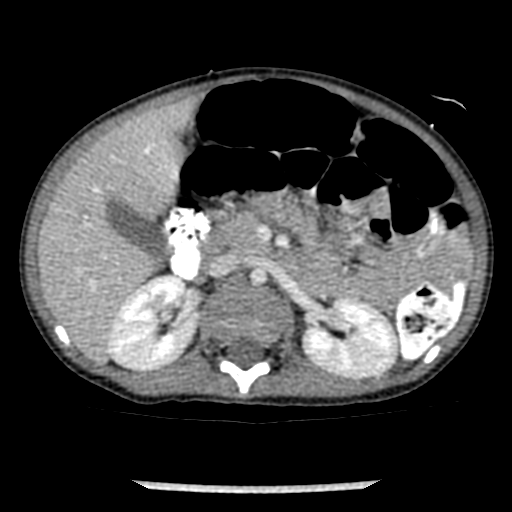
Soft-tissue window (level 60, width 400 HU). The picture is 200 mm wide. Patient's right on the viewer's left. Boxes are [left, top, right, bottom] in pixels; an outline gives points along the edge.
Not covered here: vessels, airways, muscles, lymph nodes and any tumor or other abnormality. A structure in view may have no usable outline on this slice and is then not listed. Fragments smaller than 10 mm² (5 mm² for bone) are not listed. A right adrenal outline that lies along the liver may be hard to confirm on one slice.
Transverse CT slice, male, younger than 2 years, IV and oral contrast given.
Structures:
- Spinal canal: [227, 337, 262, 366]
- Liver: outline 198,93 203,95 179,136 187,151 179,162 175,194 165,211 154,217 115,195 106,194 100,200 101,215 112,236 162,266 142,281 116,310 106,333 107,361 99,364 69,336 51,311 42,291 37,250 48,207 66,172 105,134 144,112
- Gallbladder: outline 108,196 117,198 135,207 148,216 163,231 169,242 169,252 166,257 156,258 142,253 123,242 114,234 104,215 103,204 105,198
- Pancreas: [221, 213, 262, 246]
- Duodenum: outline 212,222 219,223 218,233 221,239 226,244 236,246 240,250 238,252 228,251 219,253 214,256 209,264 205,279 201,283 197,283 195,281 195,277 200,268 202,250 210,235; [279, 250, 301, 269]
- Small intestine: outline 368,116 387,119 411,131 443,162 453,181 454,194 465,211 473,245 474,265 469,281 457,277 448,292 423,280 401,296 390,311 353,295 317,297 301,288 291,276 301,269 304,254 297,239 286,228 238,201 207,199 180,186 180,165 198,146 259,150 269,154 313,150 341,158 355,151 358,127
- Large intestine: outline 182,198 190,198 200,203 209,219 209,228 200,248 195,274 191,279 177,275 168,266 172,244 166,230 165,219 170,207; outline 269,77 303,80 346,98 359,112 352,151 333,156 311,148 275,152 253,147 229,147 202,139 194,132 194,117 211,89 226,82; outline 459,279 465,281 467,290 455,325 417,358 412,360 404,358 400,350 395,322 399,302 424,282 450,295 454,283
- Right kidney: outline 165,275 180,279 184,292 168,306 166,315 157,324 157,334 167,334 193,312 197,312 195,331 183,352 169,364 152,370 131,369 115,361 108,352 107,342 112,322 123,303 137,289 149,280
- Left kidney: outline 341,297 366,302 379,310 392,326 397,338 397,357 382,373 361,378 342,377 322,369 304,353 302,336 307,328 321,327 342,340 356,328 334,309 334,301
- Bones: [55, 326, 69, 344]; outline 223,361 228,361 243,371 247,371 258,363 265,362 268,365 269,370 266,373 259,375 249,385 247,391 245,393 242,393 237,382 232,376 228,372 221,370 220,364; [424, 346, 439, 362]
- Skin surface: outline 234,72 332,80 376,92 429,127 473,177 483,197 493,236 493,269 487,302 479,323 462,349 440,372 417,389 387,401 332,408 140,404 122,399 73,372 54,354 38,331 20,283 20,237 34,188 56,152 91,120 131,98 186,78